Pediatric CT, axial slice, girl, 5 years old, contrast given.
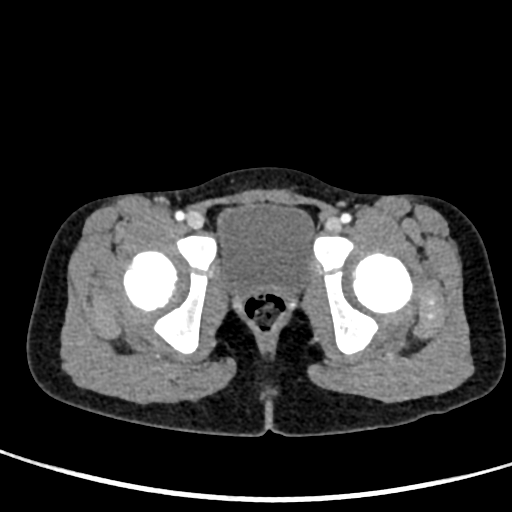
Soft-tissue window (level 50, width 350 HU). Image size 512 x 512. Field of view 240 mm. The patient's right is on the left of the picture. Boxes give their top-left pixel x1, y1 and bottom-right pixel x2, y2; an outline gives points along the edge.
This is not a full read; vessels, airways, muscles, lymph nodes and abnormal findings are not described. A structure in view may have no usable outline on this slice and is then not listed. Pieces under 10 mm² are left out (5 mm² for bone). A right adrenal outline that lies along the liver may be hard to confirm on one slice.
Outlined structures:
| Organ or tissue | Where |
|---|---|
| Head of the right femur | outline [141, 252, 157, 252, 162, 254, 171, 262, 177, 273, 177, 290, 172, 299, 162, 307, 153, 309, 139, 307, 132, 302, 126, 292, 124, 284, 126, 267]; area 5.5 cm² |
| Bladder | outline [254, 204, 290, 206, 310, 217, 314, 228, 312, 268, 300, 293, 292, 294, 271, 285, 238, 291, 226, 287, 222, 274, 218, 215, 226, 208]; area 16.8 cm² |
| Rectum | x1=241 y1=292 x2=288 y2=337; area 3.5 cm² |
| Head of the left femur | outline [376, 253, 392, 256, 400, 260, 406, 267, 411, 279, 411, 296, 404, 305, 392, 312, 379, 312, 368, 308, 356, 297, 354, 292, 353, 279, 356, 266, 366, 256]; area 6.2 cm² |
| Remaining bones | outline [192, 273, 204, 275, 207, 282, 200, 314, 198, 344, 193, 351, 184, 353, 167, 342, 154, 329, 154, 326, 160, 318, 178, 308, 186, 300, 190, 291, 190, 275]; x1=177 y1=236 x2=216 y2=270; x1=314 y1=236 x2=353 y2=271; outline [338, 271, 341, 272, 341, 290, 345, 300, 353, 309, 370, 317, 377, 325, 377, 329, 369, 342, 362, 349, 350, 354, 343, 352, 336, 343, 324, 279, 326, 275, 334, 274] |
| Body surface (skin) | outline [255, 167, 298, 170, 359, 192, 431, 196, 462, 212, 478, 232, 487, 252, 509, 343, 505, 368, 494, 387, 469, 404, 411, 423, 314, 437, 231, 437, 160, 429, 91, 413, 47, 394, 30, 370, 26, 341, 44, 261, 64, 221, 85, 204, 108, 196, 184, 188, 227, 172] |